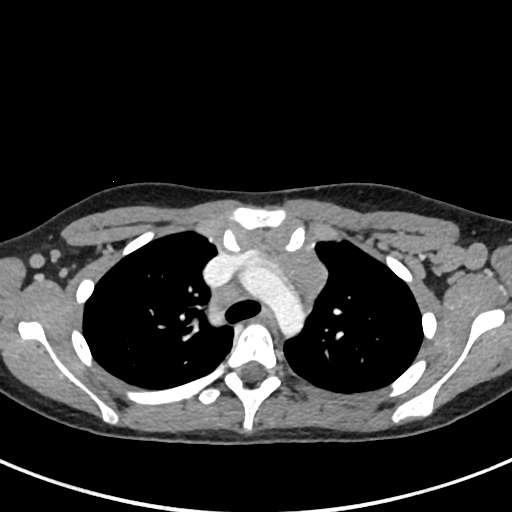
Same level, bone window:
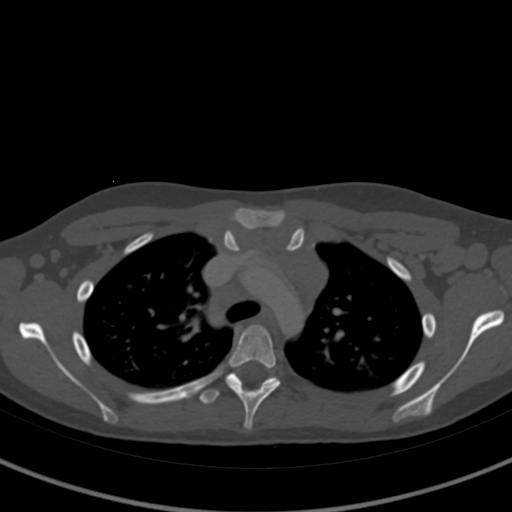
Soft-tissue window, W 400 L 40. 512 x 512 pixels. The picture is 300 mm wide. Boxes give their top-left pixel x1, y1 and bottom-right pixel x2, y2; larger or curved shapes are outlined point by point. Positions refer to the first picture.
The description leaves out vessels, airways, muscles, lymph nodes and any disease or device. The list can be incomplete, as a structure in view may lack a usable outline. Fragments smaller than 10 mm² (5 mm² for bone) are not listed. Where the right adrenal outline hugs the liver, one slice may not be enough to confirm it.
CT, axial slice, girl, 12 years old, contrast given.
Anatomy:
The right lung is at outline [182, 232, 194, 232, 204, 237, 215, 249, 215, 254, 201, 270, 208, 290, 207, 300, 195, 307, 213, 327, 229, 326, 232, 329, 231, 347, 211, 371, 200, 377, 171, 387, 142, 387, 112, 374, 94, 358, 83, 332, 84, 308, 97, 283, 123, 258, 154, 240] with a hole [193, 317, 200, 320, 199, 329, 193, 334, 188, 324]; x1=226 y1=302 x2=247 y2=323. Vertebral canal at x1=240 y1=362 x2=265 y2=383. The esophagus is at outline [264, 310, 272, 313, 276, 320, 278, 330, 275, 333, 273, 333, 264, 323, 258, 321, 256, 318]. The thymus is at outline [306, 244, 313, 250, 327, 271, 326, 279, 311, 303, 305, 301, 287, 273, 272, 257, 280, 252, 297, 251]. The left lung is at outline [321, 242, 350, 243, 387, 267, 403, 281, 413, 296, 421, 317, 421, 343, 409, 365, 386, 385, 352, 392, 320, 387, 299, 375, 284, 353, 285, 344, 301, 333, 328, 280, 328, 268, 316, 251, 317, 244]. Bone at outline [20, 322, 37, 322, 42, 327, 46, 341, 57, 359, 83, 386, 116, 415, 117, 420, 115, 422, 113, 421, 114, 418, 112, 416, 109, 417, 108, 421, 106, 421, 103, 418, 102, 411, 97, 402, 84, 389, 72, 381, 57, 366, 46, 347, 39, 340, 22, 338, 18, 329]; outline [74, 331, 78, 332, 82, 336, 89, 349, 91, 357, 89, 365, 87, 365, 80, 359, 73, 346, 72, 333]; x1=76 y1=279 x2=93 y2=302; x1=123 y1=232 x2=153 y2=254; outline [220, 367, 222, 367, 222, 371, 219, 375, 197, 392, 186, 398, 170, 402, 146, 404, 139, 403, 131, 399, 128, 395, 129, 393, 157, 392, 182, 386, 201, 378, 204, 378]; x1=199 y1=390 x2=219 y2=403; x1=223 y1=230 x2=239 y2=251; outline [232, 372, 234, 372, 239, 378, 242, 383, 241, 386, 245, 390, 257, 389, 262, 382, 272, 376, 277, 378, 280, 382, 279, 385, 264, 398, 257, 407, 253, 415, 251, 427, 249, 429, 244, 426, 245, 410, 243, 402, 238, 395, 228, 386, 225, 380, 225, 377]; x1=228 y1=325 x2=275 y2=368; x1=233 y1=208 x2=284 y2=229; x1=286 y1=227 x2=304 y2=251; outline [389, 256, 398, 261, 409, 272, 411, 275, 411, 280, 407, 281, 403, 279, 391, 269, 386, 261, 387, 257]; outline [419, 361, 423, 361, 425, 363, 425, 366, 424, 370, 416, 382, 404, 392, 397, 395, 391, 395, 394, 390, 392, 385, 394, 382, 411, 366]; outline [498, 309, 504, 314, 503, 321, 500, 325, 482, 332, 474, 340, 460, 364, 438, 388, 433, 399, 431, 411, 426, 415, 407, 415, 395, 421, 392, 417, 401, 405, 428, 390, 453, 367, 466, 346, 474, 320, 481, 313]; x1=422 y1=312 x2=436 y2=338. Body surface (skin): outline [139, 182, 255, 192, 366, 182, 404, 188, 469, 210, 510, 219, 510, 393, 448, 425, 408, 437, 258, 445, 197, 445, 97, 435, 58, 423, 1, 395, 1, 240, 30, 230, 92, 194].